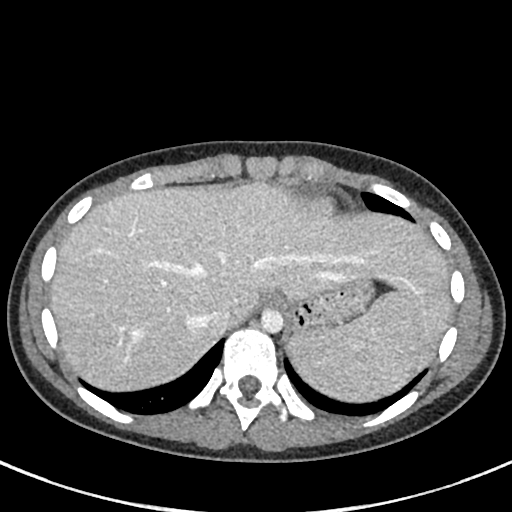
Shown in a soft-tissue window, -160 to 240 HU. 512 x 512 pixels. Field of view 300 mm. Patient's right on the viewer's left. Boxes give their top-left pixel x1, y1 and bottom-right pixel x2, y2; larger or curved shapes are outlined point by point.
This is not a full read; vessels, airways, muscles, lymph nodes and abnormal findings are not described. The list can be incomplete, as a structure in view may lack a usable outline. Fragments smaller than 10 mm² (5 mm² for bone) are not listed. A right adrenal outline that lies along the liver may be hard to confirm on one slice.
Transverse CT slice, girl aged 12, with contrast.
On this slice:
[{"structure": "spinal canal", "location": ["x1=239 y1=377 x2=260 y2=396"]},
{"structure": "right lung", "location": ["outline [218, 343, 222, 345, 221, 356, 207, 382, 187, 402, 168, 411, 134, 413, 113, 405, 94, 391, 95, 389, 109, 393, 129, 393, 167, 384, 188, 372]"], "area": "9.9 cm²"},
{"structure": "left lung", "location": ["outline [287, 364, 311, 389, 331, 400, 343, 404, 360, 405, 376, 403, 400, 392, 408, 385, 410, 386, 399, 398, 376, 411, 363, 414, 338, 413, 322, 409, 311, 403, 299, 391, 291, 380, 287, 371]", "outline [366, 192, 379, 196, 392, 204, 398, 206, 406, 212, 408, 216, 405, 217, 394, 213, 376, 211, 371, 209, 367, 206, 362, 196]"], "area": "6.4 cm²"},
{"structure": "heart", "location": ["x1=290 y1=181 x2=357 y2=215"], "area": "5.5 cm²"},
{"structure": "esophagus", "location": ["x1=260 y1=293 x2=287 y2=309"], "area": "1.2 cm²"},
{"structure": "liver", "location": ["outline [247, 183, 277, 187, 300, 205, 319, 214, 335, 217, 365, 212, 384, 214, 411, 222, 423, 230, 445, 259, 450, 288, 449, 322, 431, 361, 426, 362, 418, 324, 405, 297, 384, 281, 363, 279, 305, 299, 289, 298, 278, 291, 263, 293, 245, 321, 216, 341, 181, 375, 158, 385, 112, 391, 99, 388, 77, 374, 64, 353, 51, 303, 56, 258, 71, 229, 92, 207, 116, 196, 171, 187, 226, 187]"], "area": "175.3 cm²"},
{"structure": "spleen", "location": ["outline [390, 292, 399, 293, 409, 305, 419, 333, 424, 363, 413, 377, 396, 391, 378, 399, 347, 402, 320, 392, 300, 376, 286, 354, 285, 340, 289, 333, 304, 328, 341, 326, 360, 316, 376, 299]"], "area": "34.6 cm²"},
{"structure": "stomach", "location": ["outline [368, 280, 373, 283, 375, 294, 369, 304, 351, 319, 330, 327, 304, 326, 299, 329, 292, 327, 290, 314, 291, 308, 295, 303, 310, 300, 344, 286]"], "area": "8.9 cm²"},
{"structure": "bones", "location": ["x1=41 y1=247 x2=56 y2=280", "x1=41 y1=309 x2=57 y2=347", "outline [87, 197, 91, 198, 91, 203, 87, 211, 78, 220, 71, 223, 68, 220, 68, 214, 70, 210, 78, 202]", "outline [78, 388, 83, 388, 107, 402, 119, 413, 128, 416, 131, 420, 129, 422, 117, 421, 98, 411, 81, 397, 78, 392]", "x1=131 y1=174 x2=152 y2=189", "outline [216, 369, 218, 369, 221, 372, 221, 381, 214, 390, 209, 402, 202, 406, 200, 405, 193, 408, 190, 407, 190, 403, 204, 389]", "outline [246, 330, 260, 332, 273, 344, 277, 375, 271, 388, 279, 396, 280, 402, 276, 405, 270, 400, 259, 409, 247, 427, 242, 429, 233, 404, 220, 390, 227, 382, 224, 377, 226, 342, 235, 332] with a hole [248, 373, 255, 375, 262, 383, 260, 390, 255, 395, 262, 402, 257, 408, 245, 408, 236, 401, 241, 395, 237, 386, 238, 380]", "outline [284, 374, 287, 377, 295, 394, 312, 412, 313, 417, 311, 419, 304, 419, 294, 415, 288, 409, 286, 402, 277, 386, 278, 381]", "outline [412, 392, 416, 392, 417, 396, 409, 407, 385, 421, 374, 425, 364, 425, 367, 422, 378, 417, 390, 406]", "outline [376, 184, 386, 186, 400, 193, 409, 202, 409, 205, 403, 207, 378, 194, 373, 188, 373, 186]", "outline [432, 222, 438, 224, 448, 235, 450, 239, 450, 246, 448, 249, 442, 247, 433, 236, 430, 229, 430, 224]", "x1=439 y1=327 x2=456 y2=361", "x1=451 y1=271 x2=464 y2=302"]},
{"structure": "skin surface", "location": ["outline [215, 140, 303, 140, 367, 152, 413, 170, 452, 203, 475, 235, 495, 272, 506, 314, 505, 334, 495, 365, 462, 406, 432, 427, 373, 451, 302, 463, 231, 463, 179, 457, 109, 439, 68, 421, 32, 390, 10, 348, 6, 304, 20, 253, 41, 217, 70, 187, 109, 164, 152, 150]"]}]